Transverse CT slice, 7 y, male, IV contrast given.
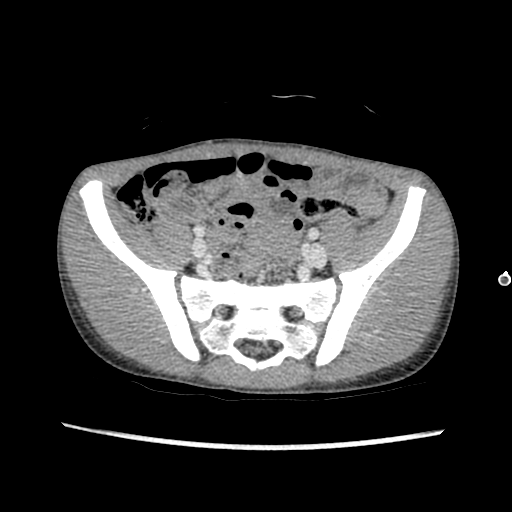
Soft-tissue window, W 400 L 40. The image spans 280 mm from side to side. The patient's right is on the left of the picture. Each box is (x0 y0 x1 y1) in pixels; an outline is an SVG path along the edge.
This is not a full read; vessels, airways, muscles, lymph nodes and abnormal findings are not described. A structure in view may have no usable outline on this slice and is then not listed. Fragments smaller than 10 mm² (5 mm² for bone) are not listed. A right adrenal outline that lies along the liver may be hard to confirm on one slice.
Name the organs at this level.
Small intestine and large intestine.
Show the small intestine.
Outline M253 151L300 164L346 170L376 180L387 192L385 209L378 217H370L358 204L341 195L321 191L304 193L296 201V211L304 223L297 262L289 267L266 262L249 277L222 280L212 275V253L206 243L202 223L166 220L151 228H143L125 219L117 207V187L147 166L164 161Z.
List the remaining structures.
Large intestine: (297 194 366 224)
Bones: outline M93 180L101 182L102 196L111 224L133 254L153 268L176 272L174 287L177 300L186 317L198 359H189L177 349L145 282L104 245L94 231L79 192Z; outline M183 276L207 282L232 280L250 287H277L332 278L336 286L335 299L329 314L318 322L307 320L295 304L280 306L279 314L283 320L296 326L310 325L316 342L300 358L286 356L278 365L252 370L228 354L207 349L200 338V332L214 318L226 322L232 320L238 312L236 305L217 304L208 319L202 322L193 320L182 299L180 284Z with a hole M239 337L272 338L279 340L284 348L268 360L257 363L232 345Z; outline M410 186L425 190L413 237L403 251L374 280L350 324L338 354L327 363L317 365L316 357L328 322L340 300L342 283L339 275L365 265L389 241L397 227Z
Skin surface: outline M214 139L306 144L413 168L434 182L453 217L458 238L459 269L447 330L436 352L422 368L400 381L354 391L245 394L132 375L104 361L87 345L68 312L57 265L58 223L72 183L86 168L101 162L153 156Z